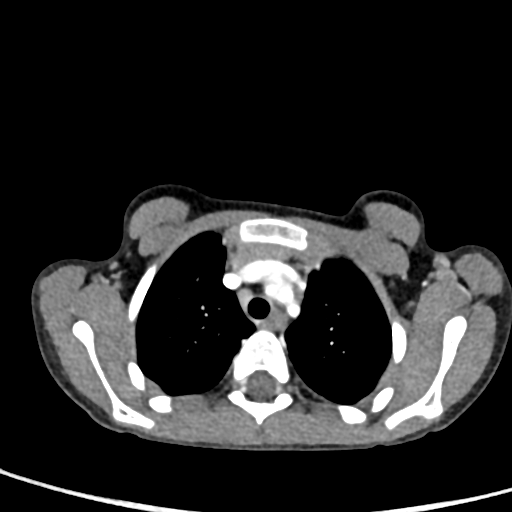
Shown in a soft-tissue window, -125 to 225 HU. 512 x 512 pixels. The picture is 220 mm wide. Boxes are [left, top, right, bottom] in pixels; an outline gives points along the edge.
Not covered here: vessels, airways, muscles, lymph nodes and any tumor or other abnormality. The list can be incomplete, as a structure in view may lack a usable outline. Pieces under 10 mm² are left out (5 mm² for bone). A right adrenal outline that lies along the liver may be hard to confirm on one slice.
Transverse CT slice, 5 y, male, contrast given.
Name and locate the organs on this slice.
Spinal canal: outline 257,372 262,372 270,375 276,383 275,393 269,399 256,399 252,397 248,391 248,380 253,374. Right lung: outline 208,232 219,238 219,245 225,251 221,284 233,293 241,313 253,327 247,336 239,339 237,350 223,374 210,387 202,391 169,393 140,366 138,321 146,295 165,264 193,238. Left lung at outline 328,260 347,261 365,277 383,308 391,332 387,364 373,388 353,403 332,401 312,389 292,362 285,338 286,331 302,311 310,274 319,271. The thymus is at outline 253,246 270,246 285,249 290,252 290,256 287,259 254,259 233,268 232,258 235,253 241,248. Esophagus at [261, 307, 287, 330]. Bones at outline 79,321 84,321 92,331 95,356 103,373 103,376 111,390 123,404 151,420 153,422 153,425 151,427 148,428 142,425 121,421 114,417 112,401 90,358 87,348 72,330 74,324; [128, 362, 144, 389]; [129, 267, 155, 320]; [149, 395, 170, 412]; outline 234,391 240,391 244,398 249,402 273,403 276,398 283,393 287,394 290,397 291,402 287,406 267,415 260,423 258,423 253,415 239,405 235,404 229,398 229,395; outline 262,330 271,333 278,340 281,338 283,341 281,348 288,374 287,380 284,382 279,381 266,369 256,369 242,380 238,380 234,376 234,361 244,345 243,342; outline 267,218 282,220 303,229 306,232 306,246 303,249 298,249 280,243 244,241 242,239 240,235 240,227 243,222; [339, 406, 365, 423]; [372, 387, 393, 411]; outline 457,316 461,316 465,320 466,328 458,342 452,362 441,382 441,412 431,418 419,414 412,415 392,428 389,428 385,423 389,417 418,401 430,388 441,364 445,326 452,318; [392, 322, 406, 362]. The skin surface is at outline 168,184 187,186 224,198 325,212 342,210 375,191 400,194 419,210 434,243 442,247 481,247 491,252 510,271 510,347 486,387 460,416 445,427 400,447 345,454 289,451 212,453 153,445 110,431 81,409 49,372 36,338 32,291 39,275 56,262 94,259 110,253 119,241 125,214 133,200 150,188.